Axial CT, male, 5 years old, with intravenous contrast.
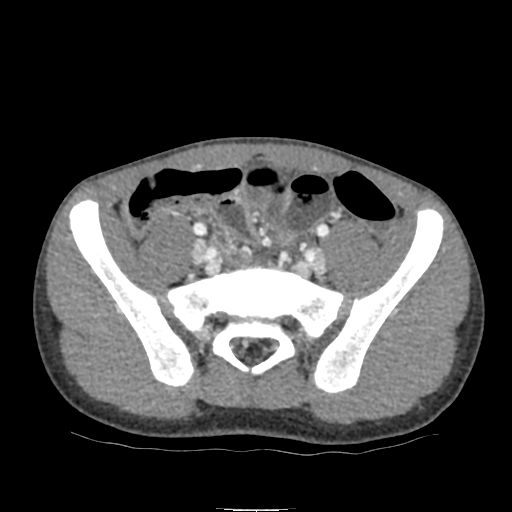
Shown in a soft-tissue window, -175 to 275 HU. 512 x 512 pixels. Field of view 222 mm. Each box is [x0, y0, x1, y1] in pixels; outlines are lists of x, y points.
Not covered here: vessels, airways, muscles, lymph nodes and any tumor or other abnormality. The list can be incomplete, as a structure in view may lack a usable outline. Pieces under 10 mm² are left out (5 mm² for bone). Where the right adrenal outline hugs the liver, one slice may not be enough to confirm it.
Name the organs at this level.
Small intestine and large intestine.
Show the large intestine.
Outline 169,166 189,170 238,166 243,170 243,177 235,190 225,197 158,213 146,234 136,239 122,224 121,203 144,175 154,169; outline 349,168 362,172 369,177 391,198 397,207 395,224 388,236 380,243 377,240 376,231 364,221 348,213 334,197 332,178 339,172.
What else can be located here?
- Small intestine: outline 253,166 276,168 288,176 319,174 329,183 334,206 326,217 291,245 282,245 272,238 274,226 255,208 251,219 263,249 260,251 247,243 239,243 238,247 247,260 246,265 240,268 227,265 222,254 212,245 210,223 205,218 191,218 186,211 230,197 240,186 246,170
- Bones: outline 84,200 97,203 105,244 120,271 136,287 155,298 167,324 190,355 193,372 183,385 169,385 155,377 136,331 79,250 69,215 72,208; outline 258,267 288,272 319,288 342,295 335,319 314,337 308,335 301,322 291,314 273,318 241,317 217,311 204,317 199,331 188,329 174,314 174,307 168,299 171,292 217,276 234,274 237,270; outline 252,320 263,324 277,325 290,339 294,347 294,353 291,356 279,361 260,373 253,373 252,368 273,355 280,344 272,337 235,336 229,340 228,344 232,353 248,368 247,371 241,370 213,351 213,341 216,335 224,330 229,324 251,322; outline 424,209 436,211 443,220 436,254 376,332 365,352 356,382 337,392 318,387 314,373 321,355 344,327 354,300 375,292 396,272 412,244 417,213
- Skin surface: outline 238,136 293,138 335,148 422,184 438,195 457,219 481,280 483,334 463,387 447,408 424,427 390,439 339,446 256,436 147,438 124,433 87,417 73,407 52,383 34,332 33,285 46,232 66,195 81,181 110,168 193,142